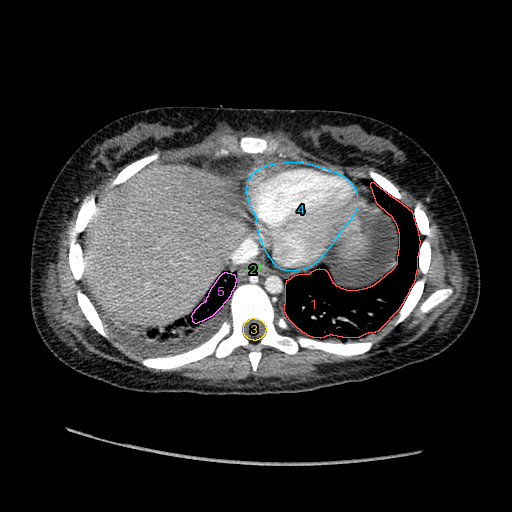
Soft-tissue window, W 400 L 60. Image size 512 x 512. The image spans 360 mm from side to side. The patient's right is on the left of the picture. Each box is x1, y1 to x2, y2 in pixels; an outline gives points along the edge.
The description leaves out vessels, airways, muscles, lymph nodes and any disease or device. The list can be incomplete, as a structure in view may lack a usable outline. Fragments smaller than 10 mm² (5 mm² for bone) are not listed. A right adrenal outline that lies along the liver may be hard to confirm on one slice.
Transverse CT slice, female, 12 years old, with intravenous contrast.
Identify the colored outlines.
1: left lung
2: esophagus
3: spinal canal
4: heart
5: right lung
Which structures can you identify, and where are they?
Right breast: outline [170, 107, 200, 107, 207, 110, 212, 118, 208, 135, 190, 145, 158, 149, 125, 161, 84, 193, 77, 193, 65, 184, 63, 171, 67, 162, 98, 130, 134, 112]; about 31.3 cm² on this slice
Liver: outline [166, 164, 191, 166, 231, 180, 240, 192, 252, 227, 191, 310, 162, 326, 137, 327, 110, 317, 92, 292, 85, 273, 88, 231, 95, 213, 111, 194, 141, 171]; about 98.1 cm² on this slice
Right lung: outline [224, 272, 234, 274, 236, 278, 235, 286, 230, 296, 212, 316, 197, 323, 194, 323, 191, 317, 192, 313, 201, 303, 206, 300, 206, 297, 211, 287, 218, 277]; about 5.3 cm² on this slice
Spinal canal: x1=243 y1=318 x2=266 y2=340
Heart: outline [283, 162, 302, 162, 334, 171, 347, 178, 357, 193, 355, 213, 331, 246, 313, 265, 298, 270, 280, 269, 272, 262, 258, 235, 256, 217, 246, 194, 247, 181, 256, 170]; about 44.3 cm² on this slice
Esophagus: x1=246 y1=263 x2=260 y2=274
Left lung: outline [371, 182, 413, 213, 420, 240, 414, 283, 399, 309, 378, 331, 359, 337, 309, 336, 297, 328, 284, 312, 286, 280, 319, 268, 325, 269, 337, 286, 357, 290, 373, 285, 397, 263, 398, 229, 392, 217, 376, 203]; about 41.2 cm² on this slice
Left breast: outline [304, 110, 358, 114, 402, 131, 431, 159, 435, 167, 431, 184, 420, 187, 370, 169, 334, 163, 314, 155, 299, 145, 289, 130, 292, 116]; about 33.2 cm² on this slice
Spleen: x1=340 y1=232 x2=369 y2=263; about 3.3 cm² on this slice
Skeleton: x1=69 y1=245 x2=84 y2=279; outline [92, 199, 97, 209, 96, 211, 82, 230, 74, 232, 73, 228, 76, 225, 76, 220, 80, 209, 86, 202]; outline [79, 292, 90, 301, 96, 311, 101, 322, 104, 334, 101, 334, 89, 322, 83, 313, 78, 303, 77, 295]; outline [154, 155, 157, 156, 155, 159, 147, 163, 125, 181, 120, 183, 113, 182, 126, 167, 139, 160]; outline [224, 323, 226, 323, 229, 326, 229, 330, 218, 341, 214, 350, 209, 355, 175, 368, 158, 369, 149, 367, 144, 363, 149, 359, 171, 357, 188, 352, 199, 347, 215, 335]; outline [252, 283, 265, 293, 271, 304, 273, 310, 273, 319, 271, 322, 275, 331, 280, 336, 289, 338, 297, 344, 298, 348, 294, 354, 289, 354, 271, 345, 263, 344, 261, 341, 267, 331, 266, 325, 262, 320, 251, 317, 242, 324, 242, 334, 248, 342, 245, 345, 236, 346, 229, 354, 223, 357, 219, 358, 216, 355, 219, 345, 233, 333, 231, 304, 234, 292, 240, 286]; x1=241 y1=138 x2=266 y2=152; x1=249 y1=351 x2=261 y2=370; x1=280 y1=321 x2=283 y2=325; outline [301, 339, 304, 339, 306, 341, 312, 340, 318, 342, 341, 344, 368, 343, 370, 345, 369, 348, 362, 353, 344, 356, 327, 352, 310, 342, 308, 342, 306, 346, 303, 346, 300, 344]; outline [371, 172, 385, 178, 396, 188, 400, 196, 395, 197, 385, 190, 373, 179, 370, 174]; outline [420, 281, 423, 282, 423, 289, 420, 298, 412, 310, 401, 321, 398, 321, 401, 315, 400, 312, 413, 286]; outline [418, 205, 419, 209, 425, 214, 428, 219, 428, 227, 430, 230, 429, 234, 422, 233, 416, 222, 414, 212]; x1=419 y1=242 x2=431 y2=272; outline [438, 290, 450, 290, 451, 292, 449, 292, 444, 299, 428, 310, 424, 312, 422, 311, 421, 306]
Outer skin contour: outline [166, 106, 335, 110, 378, 120, 412, 137, 449, 182, 473, 240, 479, 267, 479, 296, 463, 332, 447, 348, 422, 361, 368, 379, 294, 393, 206, 395, 200, 392, 136, 391, 84, 375, 61, 361, 40, 336, 30, 303, 32, 241, 42, 204, 65, 163, 90, 136, 129, 114]